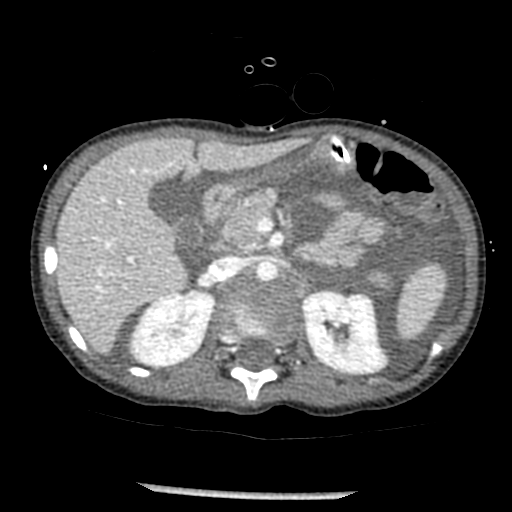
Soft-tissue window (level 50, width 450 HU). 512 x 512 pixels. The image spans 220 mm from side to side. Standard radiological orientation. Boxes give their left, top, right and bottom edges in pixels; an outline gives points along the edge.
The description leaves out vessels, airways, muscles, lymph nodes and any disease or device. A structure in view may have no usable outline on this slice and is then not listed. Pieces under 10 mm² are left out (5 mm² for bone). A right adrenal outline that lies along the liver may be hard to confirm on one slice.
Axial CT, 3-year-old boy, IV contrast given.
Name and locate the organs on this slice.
Liver at outline (158, 137) (193, 140) (194, 157) (196, 146) (203, 141) (254, 145) (295, 137) (311, 139) (259, 165) (202, 169) (185, 181) (182, 180) (182, 170) (151, 185) (147, 205) (172, 232) (174, 252) (187, 273) (186, 285) (157, 295) (134, 309) (120, 324) (110, 350) (101, 354) (74, 324) (59, 294) (58, 221) (72, 190) (91, 166) (118, 148). Right kidney: outline (169, 293) (210, 294) (214, 304) (209, 321) (201, 344) (189, 357) (168, 366) (146, 365) (131, 354) (130, 335) (144, 311) (155, 300). Gallbladder at left=173, top=215, right=203, bottom=246. Duodenum at outline (227, 180) (238, 180) (241, 182) (242, 186) (227, 201) (217, 221) (211, 226) (207, 225) (204, 221) (202, 207) (204, 193) (212, 185); left=294, top=242, right=316, bottom=253. The pancreas is at left=222, top=187, right=277, bottom=247. The spinal canal is at left=236, top=337, right=275, bottom=368. The stomach is at left=296, top=134, right=352, bottom=174. The left kidney is at outline (323, 291) (341, 296) (363, 294) (371, 300) (379, 344) (388, 358) (388, 363) (383, 368) (372, 373) (346, 373) (317, 359) (308, 341) (302, 302) (307, 296). Small intestine: outline (323, 191) (340, 194) (347, 200) (349, 210) (359, 210) (369, 216) (381, 217) (389, 225) (388, 231) (375, 244) (368, 246) (358, 263) (350, 269) (321, 265) (312, 258) (322, 234) (338, 215) (337, 211) (328, 209) (311, 199) (312, 195); left=367, top=270, right=393, bottom=290. Large intestine at outline (359, 140) (396, 150) (426, 170) (433, 180) (437, 196) (445, 204) (443, 217) (433, 224) (428, 224) (415, 216) (404, 215) (364, 183) (354, 172) (354, 146). The spleen is at outline (429, 263) (438, 264) (445, 272) (447, 278) (445, 291) (437, 309) (426, 326) (414, 337) (403, 339) (399, 335) (396, 326) (400, 293) (409, 275). The skeleton is at left=44, top=246, right=57, bottom=273; left=69, top=327, right=86, bottom=350; left=130, top=367, right=149, bottom=376; outline (235, 367) (241, 367) (255, 373) (269, 368) (274, 371) (276, 377) (275, 379) (266, 381) (261, 385) (255, 399) (249, 399) (244, 384) (237, 378) (233, 377) (231, 374) (231, 371); left=434, top=344, right=441, bottom=352. Outer skin contour: outline (315, 117) (365, 122) (413, 141) (442, 160) (471, 197) (484, 237) (485, 288) (472, 335) (450, 368) (426, 390) (403, 403) (329, 417) (289, 408) (233, 414) (145, 405) (110, 393) (79, 373) (55, 346) (42, 325) (34, 302) (30, 273) (34, 217) (45, 186) (62, 161) (94, 136) (133, 122) (195, 118) (271, 125).